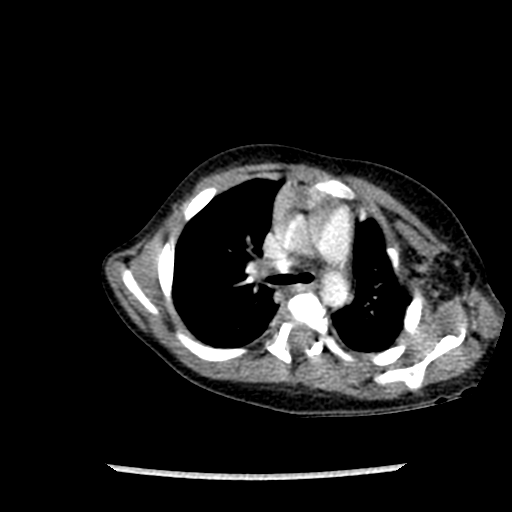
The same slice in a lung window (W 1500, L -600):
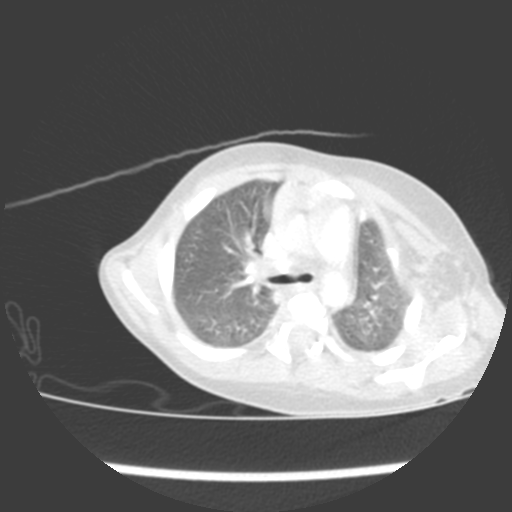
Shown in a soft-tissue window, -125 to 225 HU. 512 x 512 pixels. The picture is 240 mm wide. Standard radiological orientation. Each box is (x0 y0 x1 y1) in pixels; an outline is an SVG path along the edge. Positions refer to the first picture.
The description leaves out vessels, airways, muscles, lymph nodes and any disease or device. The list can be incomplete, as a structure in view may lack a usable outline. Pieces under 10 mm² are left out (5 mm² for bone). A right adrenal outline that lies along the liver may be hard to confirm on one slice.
CT, axial slice, 2 y, male, with intravenous contrast.
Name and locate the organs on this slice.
Spinal canal: (287 327 312 353)
Right lung: outline M252 180L278 182L279 186L271 202L263 207L269 226L258 250L249 231L237 244L244 254L241 262L243 277L235 280L225 295L235 288L249 286L254 298L264 286L270 290L269 299L275 308L256 337L236 346L214 345L199 338L176 307V247L184 229L200 211L218 196Z
Left lung: outline M368 220H372L379 230L384 256L389 263L393 281L399 289L402 303L399 311L401 325L396 335L382 349L366 351L355 349L345 342L333 316L351 306L356 298L358 234L360 225Z with a hole M365 301H371L382 308L375 319L370 317L366 321L360 320L368 314L362 306Z
Thymus: outline M291 185L307 186L313 188L316 191V193L314 195L301 199L293 204L277 221H274L273 212L276 196L284 186Z
Esophagus: (284 284 307 293)
Bones: outline M126 271H129L131 273L135 283L141 292L155 308L156 310L154 312L149 310L127 287L123 278L124 273Z; (157 245 173 295); outline M181 337L187 338L193 342L208 348L220 350L237 349L242 351L238 355L225 360H208L199 356L187 347L182 341Z; (184 189 215 218); outline M285 323H289L292 325L286 340L285 348L290 356L288 362L280 359L268 349L269 346H271L275 342V336L278 335L282 325Z; outline M302 293H311L324 310L322 316L325 319V324L327 328L324 334L309 326L305 322L296 319L288 307L289 301L294 296Z; (306 338 347 358); (316 180 355 199); (374 345 403 365); outline M460 328H463L465 330L461 342L457 346L437 356L426 365L421 382L417 387L411 388L402 379L389 382L387 381L383 383L376 379L377 377L390 370L410 368L420 363L426 357V354L431 352L435 348L436 344L439 343L444 337L448 335L458 337L462 332Z; (388 248 397 265); (405 298 421 334)
Skin surface: outline M260 143L293 146L387 166L424 185L450 208L476 248L502 312L491 354L470 388L452 399L407 411L348 417L293 416L230 399L196 385L171 368L128 328L104 290L102 267L108 255L137 232L198 165L225 150Z